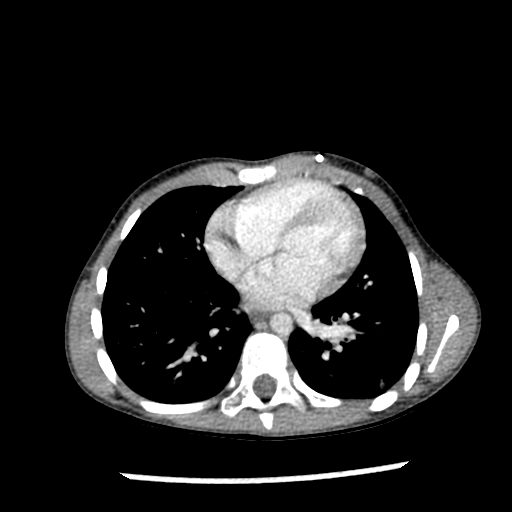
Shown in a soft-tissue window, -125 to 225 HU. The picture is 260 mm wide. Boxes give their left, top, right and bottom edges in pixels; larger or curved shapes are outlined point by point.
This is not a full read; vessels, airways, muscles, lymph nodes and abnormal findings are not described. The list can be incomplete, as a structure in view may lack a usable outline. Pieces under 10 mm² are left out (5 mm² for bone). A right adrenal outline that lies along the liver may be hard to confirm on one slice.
Axial CT, girl aged 7, IV and oral contrast given.
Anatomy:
| Organ or tissue | Where |
|---|---|
| Spinal canal | left=253, top=375, right=275, bottom=397 |
| Right lung | outline (192, 185) (240, 188) (210, 216) (203, 246) (216, 271) (237, 290) (239, 308) (247, 316) (252, 329) (243, 344) (234, 372) (218, 393) (188, 403) (164, 403) (139, 395) (118, 375) (104, 344) (101, 303) (110, 263) (142, 212) (165, 193); 60.3 cm² |
| Left lung | outline (358, 198) (364, 198) (378, 210) (401, 243) (413, 279) (417, 308) (415, 341) (405, 368) (389, 384) (380, 377) (376, 391) (372, 393) (366, 392) (362, 386) (357, 389) (313, 387) (301, 375) (289, 349) (290, 337) (303, 332) (321, 343) (319, 358) (334, 364) (334, 353) (341, 354) (346, 344) (357, 342) (359, 337) (368, 334) (358, 327) (360, 311) (333, 313) (327, 321) (313, 311) (315, 306) (333, 296) (350, 280) (368, 247) (366, 220) with a hole (367, 271) (373, 275) (374, 284) (364, 292) (355, 283) (360, 282); 30.2 cm² |
| Heart | outline (298, 178) (314, 178) (329, 183) (353, 201) (365, 229) (364, 250) (346, 280) (311, 306) (303, 309) (263, 306) (239, 292) (216, 269) (205, 247) (206, 228) (213, 213) (234, 196) (252, 187); 41.8 cm² |
| Esophagus | left=251, top=307, right=268, bottom=321 |
| Left nipple region | left=363, top=169, right=376, bottom=178 |
| Bones | left=91, top=309, right=101, bottom=338; left=96, top=268, right=106, bottom=293; left=97, top=349, right=115, bottom=382; left=120, top=210, right=140, bottom=238; left=141, top=401, right=202, bottom=414; outline (260, 333) (271, 334) (281, 340) (286, 355) (285, 370) (289, 384) (301, 402) (298, 407) (287, 402) (269, 405) (276, 392) (277, 380) (268, 373) (261, 373) (252, 381) (251, 388) (265, 407) (245, 406) (230, 416) (222, 411) (222, 401) (240, 385) (244, 348) (249, 338); left=239, top=166, right=275, bottom=183; left=260, top=413, right=272, bottom=428; outline (294, 373) (297, 373) (299, 378) (309, 388) (319, 394) (330, 398) (334, 398) (338, 400) (339, 403) (335, 406) (330, 407) (313, 405) (309, 398) (295, 386) (293, 381); left=370, top=391, right=397, bottom=410; left=404, top=363, right=419, bottom=390; left=409, top=253, right=422, bottom=294; left=417, top=324, right=426, bottom=354; outline (452, 315) (457, 317) (458, 327) (448, 337) (443, 345) (434, 369) (432, 371) (428, 371) (428, 367) (432, 362) (441, 343) (443, 335) (446, 330) (448, 319) |
| Skin surface | outline (295, 151) (321, 151) (344, 156) (377, 173) (396, 192) (424, 238) (470, 286) (480, 309) (480, 328) (475, 345) (457, 374) (437, 393) (396, 419) (366, 429) (301, 439) (213, 436) (164, 429) (111, 409) (88, 395) (72, 375) (66, 358) (66, 313) (82, 269) (124, 201) (148, 179) (183, 162) (208, 157) (258, 159) |